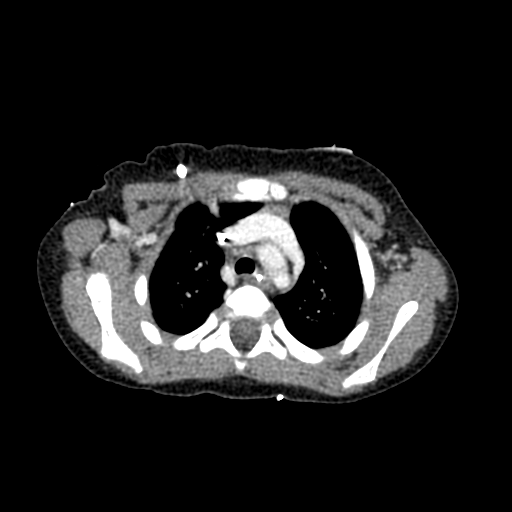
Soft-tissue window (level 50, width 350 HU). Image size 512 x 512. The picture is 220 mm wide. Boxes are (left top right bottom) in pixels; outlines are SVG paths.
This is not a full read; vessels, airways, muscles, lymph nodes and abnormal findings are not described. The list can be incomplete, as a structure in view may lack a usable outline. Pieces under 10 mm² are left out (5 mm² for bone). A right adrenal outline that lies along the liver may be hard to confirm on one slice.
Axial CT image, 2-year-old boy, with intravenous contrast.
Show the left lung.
Outline M310 203L324 208L342 228L355 258L361 286L353 324L340 339L328 345H309L301 341L287 327L275 303L278 297L294 289L306 267V253L291 217L294 209Z.
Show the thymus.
At (258 203 289 218).
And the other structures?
- Right lung: outline M192 206H202L211 217L200 235L205 241L209 234L211 242L222 255L217 274L223 287L219 303L208 311L203 320L196 327L178 333L165 329L158 322L152 304L150 282L160 257L178 229L180 217Z with a hole M204 257L209 260L210 267L205 266L195 272L193 266Z with a hole M191 287H198L200 291L188 300L183 297V292Z; (215 204 256 227)
- Vertebral canal: (230 318 260 350)
- Esophagus: (243 270 271 289)
- Bone: outline M98 273L105 275L110 287L111 318L114 330L124 344L137 357L141 367L139 372L118 359L107 358L101 352L102 327L94 312L90 297L86 290V284L89 278L93 274Z; (134 275 146 304); (141 321 161 344); outline M211 314L216 317L217 323L201 339L204 340L213 334L222 323L227 322L229 327V338L232 345L239 354L238 356H233L221 347H214L205 352L202 351L200 349L199 342L189 349H177L174 346V343L177 339L199 328L206 322Z; (226 285 270 317); (234 179 285 199); (236 362 244 368); outline M265 324H267L270 327V332L273 338L285 349L286 354L284 358L281 359L269 351H262L257 355L251 357L248 356V354L259 340L262 331V326Z; outline M278 319L281 320L285 329L297 341L317 352L322 357V359L318 362L311 363L302 361L293 355L289 351L283 340L274 330L273 326Z; (341 321 368 354); outline M409 301H415L418 307L387 345L377 365L374 378L369 381L361 383H353L345 387L343 385L344 381L353 373L370 362L385 345L399 309Z; outline M355 235L365 245L373 269L374 286L369 297L367 296L364 281L360 270Z
- Body surface (skin): outline M173 143L331 146L353 152L379 169L392 182L445 257L456 281L455 317L434 357L402 383L376 395L346 403L166 395L112 383L84 367L58 336L44 305L37 277L40 244L65 210L77 201H84L92 190L98 189L112 168L128 161L142 163L152 150Z